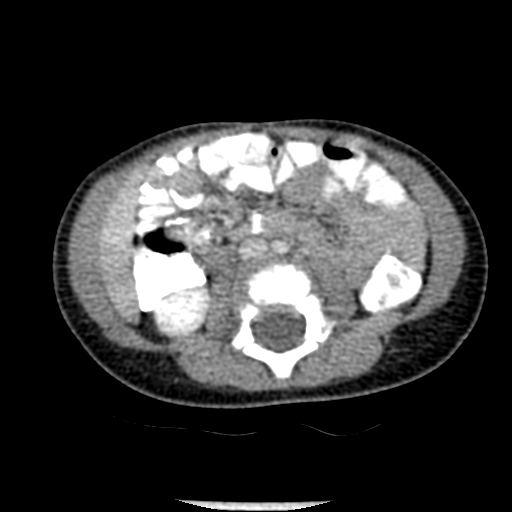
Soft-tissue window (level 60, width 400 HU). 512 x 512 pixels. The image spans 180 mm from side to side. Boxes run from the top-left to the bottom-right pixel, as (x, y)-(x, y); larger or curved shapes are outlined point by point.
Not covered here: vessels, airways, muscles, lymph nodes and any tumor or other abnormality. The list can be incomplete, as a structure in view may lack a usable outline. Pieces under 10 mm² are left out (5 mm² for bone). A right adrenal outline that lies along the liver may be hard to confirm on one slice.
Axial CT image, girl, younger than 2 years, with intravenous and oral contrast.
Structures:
- Liver: outline (137, 165) (141, 166) (141, 173) (133, 194) (129, 227) (131, 272) (138, 315) (133, 323) (127, 323) (112, 305) (101, 276) (99, 236) (112, 199)
- Large bowel: outline (234, 132) (251, 132) (252, 135) (245, 151) (215, 183) (214, 263) (211, 273) (204, 283) (170, 291) (144, 311) (132, 259) (136, 195) (143, 176) (158, 158) (171, 151); outline (385, 253) (395, 256) (416, 271) (420, 276) (421, 283) (416, 295) (408, 302) (384, 311) (371, 311) (361, 304) (359, 293)
- Right kidney: outline (202, 286) (207, 289) (210, 296) (209, 309) (202, 325) (193, 333) (186, 336) (169, 337) (163, 335) (158, 330) (154, 318) (154, 309) (158, 301) (165, 295) (177, 290)
- Small bowel: outline (264, 136) (345, 144) (380, 160) (400, 180) (421, 212) (428, 235) (424, 269) (414, 268) (376, 239) (373, 234) (376, 208) (362, 204) (350, 193) (327, 193) (326, 167) (321, 162) (301, 168) (268, 194) (222, 191) (223, 178) (249, 152) (256, 138)
- Bone: outline (292, 267) (302, 272) (309, 280) (310, 288) (307, 294) (318, 300) (323, 319) (332, 325) (326, 338) (317, 343) (316, 349) (297, 360) (287, 377) (277, 377) (267, 363) (246, 354) (232, 342) (244, 322) (241, 313) (248, 305) (257, 309) (257, 313) (247, 325) (253, 341) (260, 347) (283, 354) (294, 350) (305, 341) (306, 319) (302, 313) (289, 303) (267, 303) (263, 299) (256, 302) (249, 293) (250, 282) (257, 274) (264, 270) (286, 270)
- Body surface (skin): outline (296, 118) (342, 121) (383, 132) (422, 152) (455, 183) (477, 218) (487, 255) (485, 294) (470, 332) (448, 359) (427, 374) (391, 389) (346, 399) (255, 408) (201, 408) (155, 399) (123, 384) (105, 371) (79, 343) (60, 311) (54, 292) (54, 239) (60, 218) (74, 191) (105, 160) (166, 130) (202, 122)